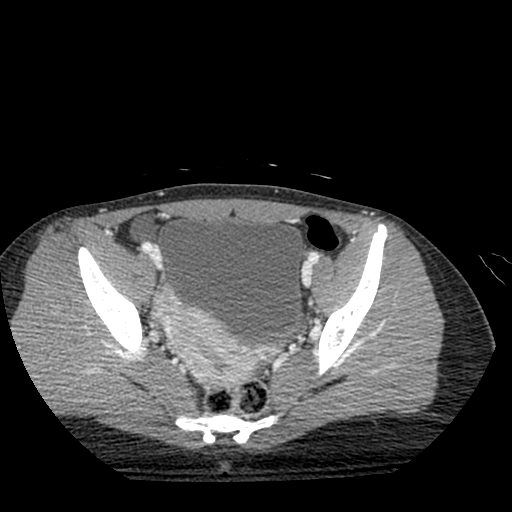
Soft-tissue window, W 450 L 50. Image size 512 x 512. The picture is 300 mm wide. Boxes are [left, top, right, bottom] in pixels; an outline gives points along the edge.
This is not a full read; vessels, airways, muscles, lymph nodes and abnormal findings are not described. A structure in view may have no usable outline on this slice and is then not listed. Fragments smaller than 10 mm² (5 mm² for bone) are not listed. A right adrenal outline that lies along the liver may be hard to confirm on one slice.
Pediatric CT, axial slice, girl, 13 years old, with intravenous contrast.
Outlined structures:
Small intestine: [130, 213, 159, 241]. Large intestine at [304, 214, 341, 251]. The urinary bladder is at outline 173,220 284,224 300,234 304,243 298,267 300,303 286,339 245,343 209,311 186,304 180,298 168,284 158,242 160,229. Rectum at outline 260,364 262,367 259,377 266,385 269,397 267,407 259,417 252,421 247,421 234,415 225,413 210,415 205,411 202,404 206,390 213,387 239,386 255,373. Uterus and cervix at outline 168,288 186,306 210,314 243,344 289,341 272,361 259,363 255,371 238,385 209,386 200,383 174,349 160,321 158,310. The gonad (ovary) is at [290, 308, 306, 341]. The bones are at outline 81,247 84,247 91,254 113,287 135,306 142,330 141,343 142,347 145,348 139,355 130,352 115,339 92,306 79,272 78,251; outline 220,415 233,416 250,423 257,422 270,416 276,416 276,419 271,425 267,427 261,427 251,432 248,438 242,443 239,443 234,439 234,436 240,431 238,429 232,431 211,430 210,432 214,437 214,440 211,443 207,443 203,439 204,433 201,430 186,430 176,424 177,419 181,416 197,419 202,417 210,418; outline 379,224 385,226 387,235 383,243 382,265 376,294 350,342 334,363 320,374 320,338 326,327 326,322 335,309 343,306 355,291 366,262 372,236 377,231. Skin surface at outline 196,183 283,186 378,208 410,224 449,259 477,297 495,345 467,400 428,445 391,472 376,475 291,481 142,481 131,479 111,467 66,428 40,394 16,346 1,289 1,252 30,225 57,210.